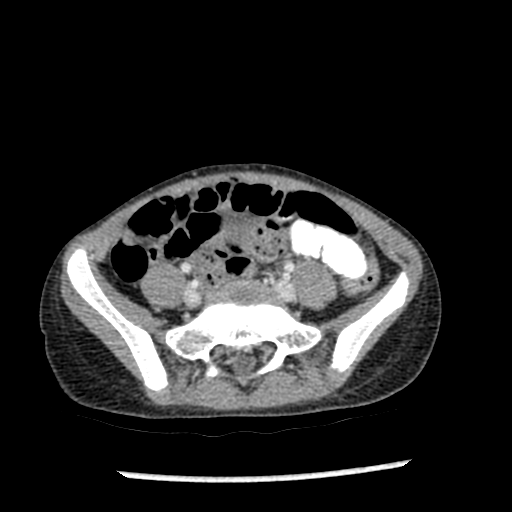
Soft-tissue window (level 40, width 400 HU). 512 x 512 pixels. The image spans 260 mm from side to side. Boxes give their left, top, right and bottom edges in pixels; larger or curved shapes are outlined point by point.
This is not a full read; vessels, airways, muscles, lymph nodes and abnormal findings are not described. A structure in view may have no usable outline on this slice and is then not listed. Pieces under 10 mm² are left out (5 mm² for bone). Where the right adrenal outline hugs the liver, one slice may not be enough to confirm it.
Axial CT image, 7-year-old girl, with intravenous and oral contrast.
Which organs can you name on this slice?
Small intestine, large intestine and urinary bladder.
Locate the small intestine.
Outline (229, 175) (282, 187) (283, 195) (277, 211) (255, 219) (228, 210) (222, 215) (220, 233) (197, 249) (189, 260) (153, 264) (135, 285) (127, 285) (115, 277) (108, 263) (108, 252) (120, 224) (136, 207) (158, 194) (206, 184); outline (294, 220) (329, 228) (356, 241) (361, 246) (368, 263) (366, 273) (355, 280) (339, 277) (315, 259) (293, 253) (290, 248) (290, 232); 32.1 cm².
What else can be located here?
Large intestine: outline (293, 188) (319, 190) (350, 213) (374, 250) (380, 271) (378, 284) (364, 295) (345, 293) (341, 286) (343, 279) (359, 281) (368, 273) (369, 262) (364, 248) (347, 235) (298, 218) (291, 221) (284, 253) (277, 259) (259, 264) (250, 278) (210, 287) (202, 283) (194, 269) (194, 255) (219, 236) (241, 246) (251, 246) (257, 225) (278, 213) (285, 192); 18.5 cm²
Urinary bladder: left=223, top=212, right=253, bottom=244; 2.1 cm²
Bones: outline (78, 249) (84, 250) (90, 271) (109, 302) (128, 321) (144, 330) (151, 338) (166, 375) (167, 384) (159, 390) (154, 390) (146, 385) (132, 352) (121, 334) (82, 297) (71, 282) (67, 265) (71, 256); outline (220, 303) (280, 307) (297, 322) (316, 328) (320, 337) (307, 349) (288, 353) (277, 367) (263, 373) (258, 372) (269, 363) (278, 348) (270, 340) (239, 347) (217, 343) (208, 351) (207, 361) (178, 354) (166, 342) (168, 331) (188, 324) (207, 307); left=206, top=366, right=217, bottom=376; outline (403, 272) (407, 278) (408, 285) (402, 305) (388, 314) (375, 326) (364, 340) (355, 358) (348, 367) (343, 371) (332, 367) (337, 339) (342, 330) (358, 320) (377, 304)
Skin surface: outline (232, 164) (268, 164) (305, 174) (376, 208) (416, 238) (433, 265) (441, 297) (439, 330) (425, 365) (408, 385) (385, 399) (362, 407) (309, 415) (150, 420) (97, 411) (78, 404) (63, 391) (54, 377) (40, 327) (42, 289) (55, 258) (66, 243) (84, 228) (160, 183) (189, 170)